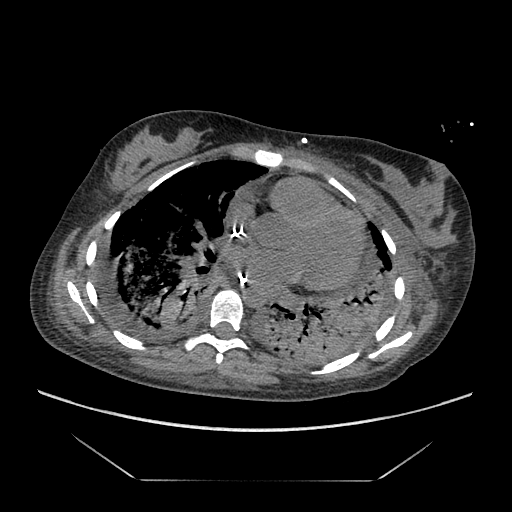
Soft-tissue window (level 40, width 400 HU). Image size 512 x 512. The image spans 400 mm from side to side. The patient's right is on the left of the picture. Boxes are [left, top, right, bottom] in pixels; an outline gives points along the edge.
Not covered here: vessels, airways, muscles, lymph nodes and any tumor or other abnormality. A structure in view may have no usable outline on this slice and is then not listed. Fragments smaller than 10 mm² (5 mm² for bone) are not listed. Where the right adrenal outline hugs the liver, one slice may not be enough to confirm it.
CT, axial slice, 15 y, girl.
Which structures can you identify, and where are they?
| Label | Position |
|---|---|
| Spinal canal | [215, 322, 233, 339] |
| Right lung | outline 226,159 251,162 266,171 234,191 221,221 223,230 220,235 208,235 197,220 194,225 200,239 191,243 192,252 165,253 161,267 148,273 135,270 137,251 133,247 128,246 117,255 112,254 112,231 124,212 182,170 203,162 |
| Left lung | outline 369,223 373,224 379,230 383,238 383,241 387,247 391,259 391,267 389,269 383,268 381,262 376,255 367,229 |
| Heart | outline 283,174 300,176 322,186 364,221 365,249 357,273 347,285 320,292 271,293 255,281 248,268 228,266 218,256 215,244 223,231 233,197 250,184 |
| Esophagus | [230, 269, 252, 289] |
| Right breast | outline 176,111 205,111 245,120 250,136 243,141 166,163 117,196 98,193 92,185 90,171 101,150 132,124 |
| Left breast | outline 345,137 380,143 442,164 466,199 473,235 471,251 456,259 430,253 372,186 339,163 335,144 |
| Bones | outline 69,282 72,283 78,291 83,306 82,307 70,296 68,291; [86, 242, 95, 264]; [86, 283, 97, 304]; [88, 316, 92, 321]; [105, 212, 119, 228]; outline 115,332 120,332 126,336 137,340 141,344 142,348 135,349 124,345 115,336; outline 182,166 184,167 165,178 153,188 150,188 150,186 161,177; outline 203,334 209,334 219,340 230,340 238,338 245,344 245,347 232,347 225,350 222,353 221,360 218,362 216,360 218,350 212,344 203,341 197,343 190,349 186,346 189,340 197,338; [210, 290, 241, 329]; [256, 150, 281, 165]; outline 354,353 357,354 357,356 349,364 334,371 327,373 318,373 327,364; outline 331,179 335,180 347,190 352,195 353,199 351,199 333,185 330,182; outline 408,332 411,334 402,344 385,349 374,357 370,356 371,354 378,351 384,345; outline 389,318 393,318 393,323 390,329 381,339 378,339 376,336 377,331 382,324; [382, 231, 395, 252]; [394, 278, 404, 297] |
| Skin surface | outline 176,110 218,112 292,132 365,138 425,156 446,167 467,199 475,255 471,280 461,308 436,348 375,391 315,401 252,401 141,385 83,363 52,346 36,327 30,307 32,275 45,245 104,146 129,125 154,114 |